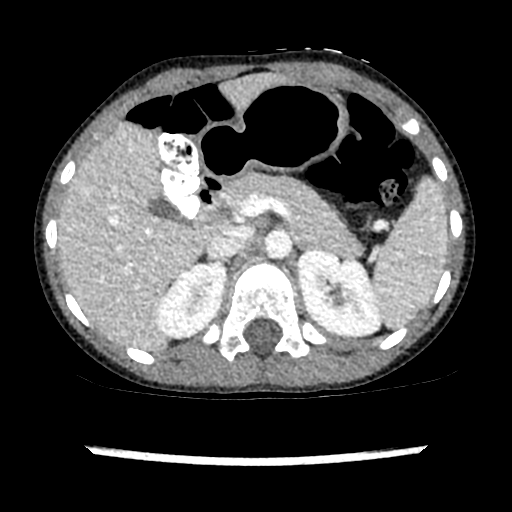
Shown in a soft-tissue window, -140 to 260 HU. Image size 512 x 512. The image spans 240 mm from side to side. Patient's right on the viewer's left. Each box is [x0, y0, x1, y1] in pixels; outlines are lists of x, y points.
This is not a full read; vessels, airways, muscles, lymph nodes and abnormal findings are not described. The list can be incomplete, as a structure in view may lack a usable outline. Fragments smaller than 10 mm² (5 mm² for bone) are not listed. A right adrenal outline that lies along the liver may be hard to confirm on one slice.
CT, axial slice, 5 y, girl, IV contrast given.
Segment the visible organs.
Liver: outline 120,120 147,131 153,140 160,193 145,202 144,213 151,218 210,235 201,255 173,278 154,306 152,322 171,341 165,349 157,352 120,343 102,333 74,296 58,253 58,221 70,180 86,155 114,130; outline 266,71 282,72 292,76 296,81 275,82 260,88 253,93 237,111 233,104 218,87 222,82 226,80 247,74. Large intestine at outline 207,82 216,85 236,114 229,119 209,123 195,137 200,180 195,195 199,202 193,219 189,220 162,194 154,135 122,117 132,106 146,99; outline 350,92 361,94 381,108 415,148 415,168 409,188 404,197 388,209 348,209 300,176 301,171 331,153 346,135 349,115 345,97. Gallbladder: [146, 198, 183, 223]. Right kidney: outline 208,261 222,262 227,271 221,302 215,317 202,330 185,339 175,339 166,335 156,326 154,320 160,300 184,270. The duodenum is at [196, 173, 234, 232]. Stomach: outline 277,84 305,84 334,93 343,105 347,120 345,131 337,143 319,159 288,173 250,169 227,180 204,170 198,149 199,135 212,124 234,120 253,96. Pancreas: outline 252,173 287,176 308,186 333,210 363,247 364,253 350,258 325,249 299,246 292,234 292,216 279,201 267,195 248,195 240,209 225,203 224,195 229,187. Spinal canal: [244, 317, 282, 351]. Left kidney: outline 307,251 321,251 341,260 355,260 364,267 381,317 377,331 358,337 341,336 324,329 309,316 297,273 298,260. The spleen is at outline 425,173 434,178 443,198 447,218 445,263 424,307 401,328 389,330 372,282 372,272 384,242. Bones at [46, 221, 56, 246]; [60, 162, 74, 183]; [66, 295, 87, 323]; [128, 348, 152, 363]; outline 262,263 274,266 284,273 294,292 298,324 310,324 324,341 307,341 308,351 298,357 287,351 279,351 276,346 283,334 281,326 267,315 258,315 248,321 242,331 248,348 228,359 222,354 218,340 209,343 204,337 212,325 220,329 224,325 232,304 234,288 244,272 251,266; [381, 329, 405, 349]; [404, 120, 418, 133]; [432, 158, 446, 179]; [434, 272, 449, 301]; [450, 211, 461, 235]. The skin surface is at outline 298,49 333,50 372,66 423,110 449,147 469,195 475,233 471,272 455,311 438,335 412,359 375,381 347,389 307,393 186,393 145,387 116,375 90,357 64,330 48,304 38,276 34,221 39,195 55,157 101,102 130,77 152,64 181,56 261,54.